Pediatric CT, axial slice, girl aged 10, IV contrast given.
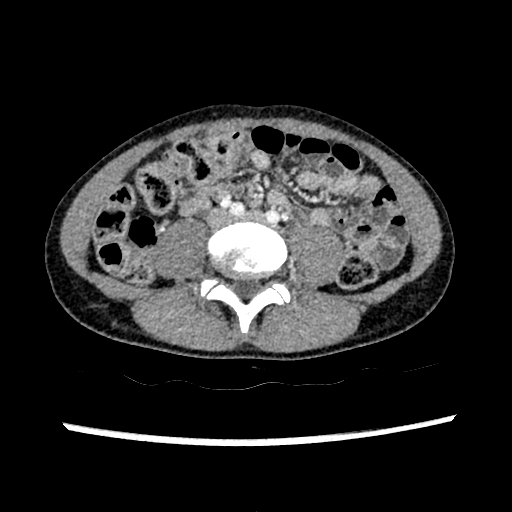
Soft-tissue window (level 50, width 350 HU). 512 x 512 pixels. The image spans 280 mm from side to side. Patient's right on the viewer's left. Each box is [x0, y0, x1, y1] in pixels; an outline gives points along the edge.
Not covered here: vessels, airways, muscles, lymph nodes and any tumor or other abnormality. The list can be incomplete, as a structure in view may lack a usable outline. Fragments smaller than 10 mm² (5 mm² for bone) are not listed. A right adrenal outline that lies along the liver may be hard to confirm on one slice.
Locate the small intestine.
Outline 259,123 299,135 349,144 358,150 365,170 372,170 394,188 409,230 407,246 394,268 385,269 362,243 348,242 320,225 291,224 281,209 266,204 266,196 273,190 284,193 305,208 335,206 342,202 337,194 330,191 299,187 295,180 300,169 297,160 281,159 266,170 246,163 236,172 245,183 239,198 224,197 203,213 193,215 180,212 178,192 171,179 146,164 154,158 163,157 169,148 185,161 184,173 188,181 195,187 207,186 222,179 232,169 244,147 248,130.
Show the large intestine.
Outline 137,168 164,176 176,196 174,206 158,220 159,239 152,258 156,277 148,286 129,283 107,272 98,262 91,232 94,218 103,203; outline 225,129 239,129 243,131 244,138 239,153 226,172 219,178 202,184 194,183 186,171 187,160 173,149 175,142 182,138 197,138; outline 353,245 359,245 370,253 379,267 380,276 377,280 361,287 354,289 343,289 336,283 335,277 347,250.
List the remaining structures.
- Bones: outline 207,279 215,280 216,282 207,291 208,293 221,284 230,290 244,305 247,305 259,293 270,288 275,283 282,284 289,293 290,298 288,302 284,301 281,304 272,302 265,305 251,319 247,331 243,332 241,330 239,317 236,311 228,303 220,299 208,299 207,293 203,296 201,294 201,285; outline 240,222 261,224 276,232 283,240 286,257 278,268 259,272 238,271 233,268 235,261 242,255 240,251 238,252 237,249 233,248 225,252 220,258 210,252 208,248 210,238 222,228
- Skin surface: outline 223,103 293,104 326,112 380,139 423,175 447,211 454,238 454,261 449,283 430,314 398,335 362,347 309,359 260,361 190,357 122,343 88,330 64,311 52,292 44,262 50,219 64,193 93,164 134,134 172,116